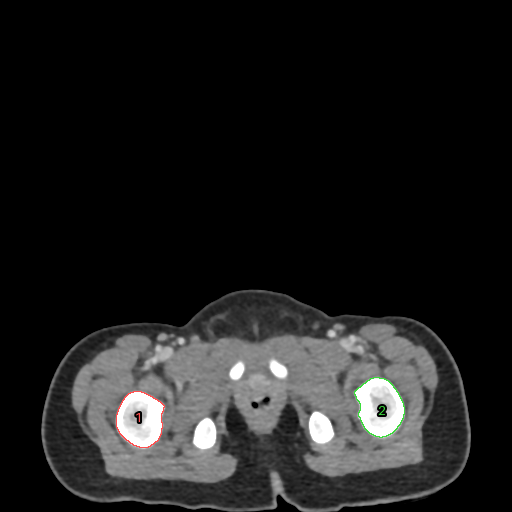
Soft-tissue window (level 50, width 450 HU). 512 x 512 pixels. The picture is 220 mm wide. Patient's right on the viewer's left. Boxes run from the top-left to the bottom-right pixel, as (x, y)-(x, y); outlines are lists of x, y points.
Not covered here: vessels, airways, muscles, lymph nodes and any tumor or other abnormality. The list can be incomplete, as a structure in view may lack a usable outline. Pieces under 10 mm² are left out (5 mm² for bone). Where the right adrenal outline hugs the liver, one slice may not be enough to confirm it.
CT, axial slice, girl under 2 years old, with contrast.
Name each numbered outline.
1: right proximal femur
2: left proximal femur
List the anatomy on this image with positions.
- Rectum: (245, 391)-(276, 423)
- Right proximal femur: (116, 391)-(164, 447)
- Left proximal femur: (354, 377)-(404, 437)
- Other bones: (193, 418)-(216, 449); (230, 362)-(244, 379); (270, 360)-(286, 377); (309, 412)-(333, 443)
- Outer skin contour: outline (240, 290) (277, 292) (330, 315) (409, 318) (431, 330) (453, 357) (467, 400) (471, 437) (467, 458) (459, 474) (441, 490) (422, 497) (377, 505) (348, 506) (336, 511) (301, 511) (281, 498) (272, 510) (219, 511) (133, 500) (92, 502) (71, 493) (52, 471) (42, 445) (44, 402) (54, 373) (68, 351) (89, 334) (110, 326) (136, 322) (181, 326) (211, 302)